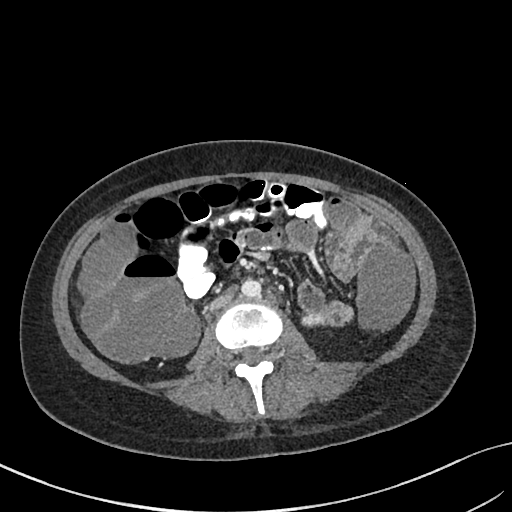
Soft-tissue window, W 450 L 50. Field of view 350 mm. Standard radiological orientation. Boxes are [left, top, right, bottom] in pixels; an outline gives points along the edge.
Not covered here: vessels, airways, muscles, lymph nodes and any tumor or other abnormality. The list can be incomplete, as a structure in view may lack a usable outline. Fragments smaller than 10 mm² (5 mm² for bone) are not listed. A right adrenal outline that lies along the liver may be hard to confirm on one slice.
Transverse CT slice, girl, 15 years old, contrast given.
On this slice:
- Small bowel: outline 253,179 296,183 344,198 388,225 396,233 399,246 378,239 372,241 357,266 356,275 345,284 330,270 325,256 327,239 320,234 314,252 326,281 304,253 281,248 271,251 266,260 243,256 230,267 224,266 216,246 219,239 235,226 231,224 217,231 206,244 209,250 206,264 216,274 215,281 201,298 190,298 178,277 179,239 187,225 178,196 215,182 245,183; [297, 278, 354, 328]; area 79.9 cm²
- Large bowel: outline 154,196 174,200 185,217 185,226 179,234 170,239 154,239 152,245 175,267 185,302 200,321 201,334 196,346 183,356 170,359 152,356 139,364 123,364 104,356 82,331 78,317 84,300 76,283 82,257 100,236 103,225 117,213 131,212 142,201; outline 375,242 390,244 407,252 415,266 413,302 406,315 395,326 384,331 361,330 357,325 358,310 355,302 357,272 362,259; area 89.7 cm²
- Bone: [215, 304, 282, 348]; outline 261,361 270,361 273,364 273,369 269,373 265,374 261,381 261,397 264,410 262,414 258,411 256,399 250,383 245,377 239,376 235,372 235,367 240,363 244,363 250,367 254,367
- Body surface (skin): outline 214,140 270,140 337,154 401,184 438,218 453,240 469,279 475,308 475,333 459,376 437,406 403,425 347,443 303,453 236,461 191,461 117,449 69,429 41,409 28,388 22,368 20,312 32,262 50,227 75,198 118,168 169,148